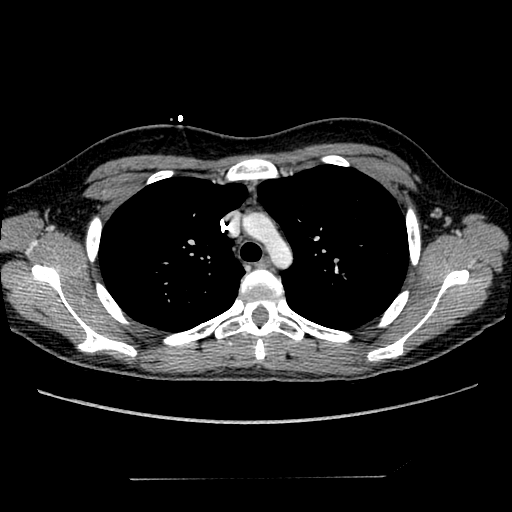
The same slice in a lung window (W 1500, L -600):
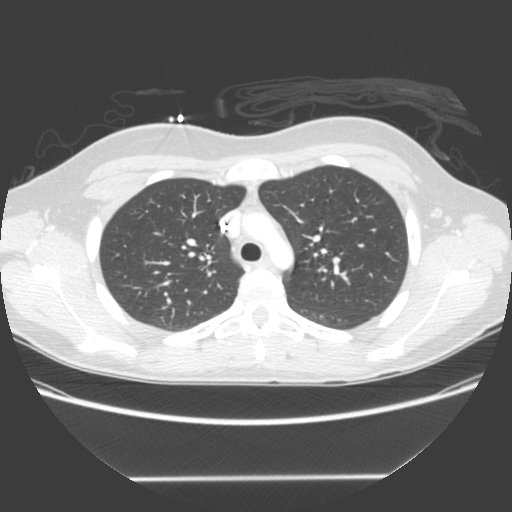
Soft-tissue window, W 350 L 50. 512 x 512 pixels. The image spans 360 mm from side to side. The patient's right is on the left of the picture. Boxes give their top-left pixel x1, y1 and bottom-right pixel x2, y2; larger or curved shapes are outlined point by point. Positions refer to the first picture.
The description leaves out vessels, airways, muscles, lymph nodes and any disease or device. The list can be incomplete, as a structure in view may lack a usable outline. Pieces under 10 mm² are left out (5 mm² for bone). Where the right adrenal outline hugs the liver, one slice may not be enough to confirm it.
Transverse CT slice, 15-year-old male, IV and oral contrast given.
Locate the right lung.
Outline [168, 178, 197, 178, 219, 186, 239, 184, 246, 190, 241, 203, 219, 219, 219, 231, 228, 238, 231, 254, 243, 269, 237, 294, 225, 310, 180, 331, 168, 331, 130, 316, 109, 291, 99, 256, 102, 232, 113, 214, 150, 184] with a hole [190, 238, 196, 242, 194, 246, 187, 243].
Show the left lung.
Outline [326, 165, 352, 168, 381, 186, 395, 201, 407, 235, 407, 267, 397, 293, 378, 315, 351, 329, 328, 327, 296, 312, 288, 304, 282, 282, 283, 272, 294, 263, 294, 251, 280, 224, 280, 181] with a hole [314, 235, 320, 237, 317, 242, 309, 237] with a hole [335, 257, 340, 259, 338, 266, 341, 272, 346, 273, 346, 281, 333, 272, 332, 260].
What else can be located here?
Vertebral canal: x1=252 y1=306 x2=268 y2=324
Esophagus: x1=257 y1=257 x2=269 y2=268
Bone: outline [35, 265, 51, 267, 57, 272, 60, 280, 61, 291, 65, 300, 75, 314, 87, 326, 101, 336, 131, 346, 136, 352, 135, 355, 133, 356, 111, 348, 102, 348, 94, 351, 82, 350, 79, 345, 83, 343, 87, 338, 85, 330, 61, 300, 58, 292, 47, 282, 42, 282, 34, 278, 31, 269]; x1=86 y1=219 x2=101 y2=260; outline [98, 284, 101, 285, 113, 299, 126, 322, 124, 323, 114, 318, 104, 307, 97, 294, 96, 287]; x1=148 y1=171 x2=172 y2=183; outline [281, 299, 299, 316, 325, 328, 344, 332, 350, 337, 343, 342, 332, 342, 305, 331, 300, 340, 295, 340, 281, 331, 271, 331, 267, 334, 253, 334, 244, 331, 220, 339, 216, 337, 214, 330, 185, 344, 171, 345, 165, 341, 169, 336, 190, 330, 224, 313, 236, 300, 240, 300, 244, 307, 248, 303, 259, 302, 250, 312, 248, 319, 260, 330, 271, 317, 270, 310, 261, 302, 269, 301, 277, 306]; x1=227 y1=159 x2=276 y2=180; outline [256, 270, 266, 270, 277, 279, 281, 285, 281, 292, 277, 293, 273, 287, 261, 281, 254, 284, 248, 284, 245, 287, 245, 289, 242, 290, 242, 284, 246, 276]; x1=255 y1=339 x2=265 y2=359; x1=323 y1=155 x2=348 y2=165; outline [460, 270, 467, 271, 469, 275, 467, 281, 463, 284, 453, 284, 445, 289, 438, 298, 437, 304, 431, 314, 419, 327, 406, 338, 402, 344, 402, 351, 400, 354, 391, 357, 374, 359, 368, 358, 370, 352, 393, 344, 413, 329, 432, 307, 446, 276, 452, 271]; outline [403, 292, 407, 292, 407, 300, 401, 311, 388, 324, 384, 326, 380, 325, 384, 314, 388, 308, 394, 300]; x1=406 y1=211 x2=420 y2=263
Body surface (skin): outline [343, 117, 374, 120, 398, 130, 420, 146, 448, 174, 493, 197, 509, 214, 510, 295, 500, 319, 467, 344, 422, 367, 385, 373, 363, 381, 169, 383, 107, 375, 68, 365, 44, 353, 12, 328, 1, 296, 0, 229, 4, 207, 16, 188, 56, 168, 99, 140, 129, 128, 179, 122, 231, 136, 261, 136, 306, 122]